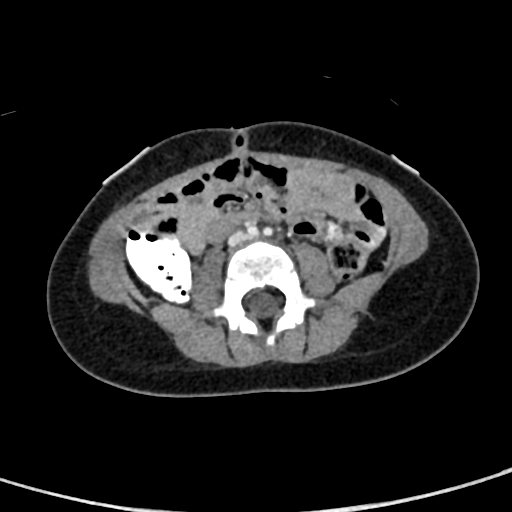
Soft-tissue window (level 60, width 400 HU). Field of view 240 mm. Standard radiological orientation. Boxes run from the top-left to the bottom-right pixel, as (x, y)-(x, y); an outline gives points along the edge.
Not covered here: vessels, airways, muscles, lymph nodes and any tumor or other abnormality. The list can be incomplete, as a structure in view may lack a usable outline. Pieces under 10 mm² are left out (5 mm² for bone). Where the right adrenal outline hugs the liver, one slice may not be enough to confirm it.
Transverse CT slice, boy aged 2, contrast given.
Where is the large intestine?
Outline (166, 214) (175, 214) (179, 217) (177, 240) (187, 251) (190, 259) (192, 292) (185, 303) (171, 302) (148, 287) (137, 276) (126, 254) (126, 227) (143, 226); outline (354, 182) (371, 189) (381, 202) (387, 217) (386, 233) (383, 241) (367, 258) (362, 272) (349, 281) (336, 283) (331, 275) (321, 232) (325, 221) (329, 218) (338, 223) (345, 233) (354, 223) (364, 219) (353, 200).
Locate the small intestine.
Outline (240, 155) (348, 175) (352, 181) (352, 201) (363, 218) (345, 231) (338, 221) (327, 217) (318, 242) (294, 234) (281, 221) (247, 220) (225, 241) (205, 246) (199, 255) (193, 255) (180, 241) (182, 218) (176, 212) (162, 213) (139, 225) (130, 222) (131, 217) (161, 191).
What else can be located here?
- Bones: outline (254, 243) (267, 243) (280, 248) (292, 263) (301, 294) (314, 302) (304, 309) (302, 321) (292, 328) (276, 331) (277, 322) (285, 313) (286, 296) (278, 287) (267, 283) (249, 289) (240, 302) (244, 316) (254, 323) (256, 333) (243, 333) (238, 326) (231, 329) (227, 318) (214, 312) (224, 303) (225, 283) (233, 255)
- Skin surface: outline (276, 120) (314, 124) (373, 146) (428, 182) (453, 207) (469, 233) (479, 266) (477, 296) (461, 330) (436, 355) (400, 375) (325, 391) (158, 397) (115, 387) (81, 369) (66, 354) (54, 334) (48, 317) (46, 286) (58, 247) (90, 199) (119, 172) (166, 138) (198, 128) (244, 128)